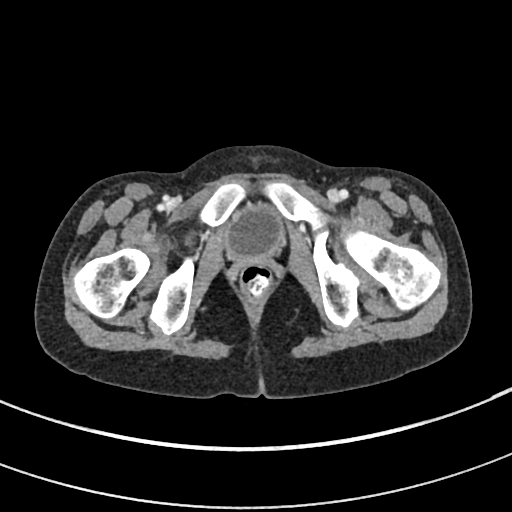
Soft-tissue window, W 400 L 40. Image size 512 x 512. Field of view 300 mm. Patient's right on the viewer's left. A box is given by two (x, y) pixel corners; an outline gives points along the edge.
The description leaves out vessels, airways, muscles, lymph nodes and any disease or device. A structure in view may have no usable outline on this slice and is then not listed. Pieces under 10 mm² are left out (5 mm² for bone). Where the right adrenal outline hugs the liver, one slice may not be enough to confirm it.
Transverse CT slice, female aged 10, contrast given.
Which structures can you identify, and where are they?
[{"structure": "right proximal femur", "location": ["outline (125, 249) (134, 249) (144, 254) (148, 259) (148, 268) (127, 294) (120, 310) (111, 317) (100, 317) (91, 312) (83, 302) (76, 290) (74, 278) (91, 260) (110, 256)"], "area": "11.5 cm²"},
{"structure": "urinary bladder", "location": ["outline (254, 203) (266, 204) (279, 213) (283, 222) (281, 242) (276, 251) (264, 259) (235, 259) (226, 252) (224, 232) (230, 220) (242, 207)"], "area": "9.6 cm²"},
{"structure": "rectum", "location": ["(239, 264)-(272, 306)"], "area": "3.8 cm²"},
{"structure": "left proximal femur", "location": ["outline (358, 231) (367, 232) (383, 241) (402, 248) (414, 249) (422, 254) (434, 265) (440, 275) (431, 295) (409, 310) (400, 309) (387, 288) (347, 251) (346, 238)"], "area": "14.0 cm²"},
{"structure": "other bones", "location": ["(151, 260)-(193, 333)", "(202, 184)-(243, 225)", "outline (272, 184) (285, 184) (307, 200) (315, 208) (320, 223) (319, 226) (314, 227) (310, 222) (304, 219) (293, 220) (286, 217) (280, 211) (269, 195) (268, 187)", "outline (323, 232) (327, 234) (325, 248) (329, 258) (335, 264) (342, 264) (358, 280) (356, 288) (357, 314) (346, 326) (334, 323) (327, 316) (324, 309) (318, 273) (314, 263) (316, 238)"]},
{"structure": "skin surface", "location": ["outline (254, 144) (289, 148) (338, 167) (389, 168) (413, 176) (428, 186) (445, 205) (455, 223) (469, 269) (473, 309) (469, 328) (459, 346) (446, 357) (384, 385) (299, 401) (243, 396) (197, 401) (155, 397) (107, 387) (57, 363) (38, 339) (34, 302) (46, 252) (72, 205) (93, 184) (110, 176) (140, 170) (173, 172) (216, 150)"]}]